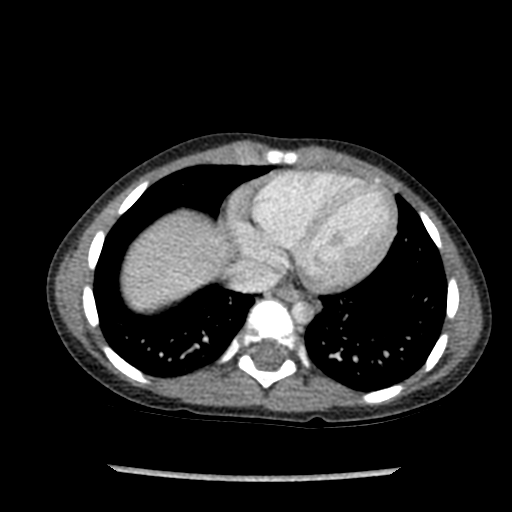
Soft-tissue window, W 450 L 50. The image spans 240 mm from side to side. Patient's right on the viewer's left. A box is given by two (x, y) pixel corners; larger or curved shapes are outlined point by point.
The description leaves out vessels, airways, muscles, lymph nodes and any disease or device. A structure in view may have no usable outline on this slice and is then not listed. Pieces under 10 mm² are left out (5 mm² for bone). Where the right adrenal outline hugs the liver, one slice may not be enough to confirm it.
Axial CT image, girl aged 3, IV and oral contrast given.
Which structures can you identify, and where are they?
[{"structure": "right lung", "location": ["outline (198, 165) (267, 166) (269, 170) (235, 187) (224, 198) (215, 216) (200, 209) (180, 206) (163, 213) (144, 227) (123, 254) (118, 270) (119, 295) (131, 312) (141, 316) (160, 314) (213, 284) (248, 294) (253, 303) (243, 324) (217, 358) (180, 374) (153, 375) (124, 359) (104, 337) (94, 297) (96, 265) (109, 231) (151, 185) (178, 170)"], "area": "about 34.0 cm² on this slice"},
{"structure": "liver", "location": ["outline (181, 209) (198, 212) (211, 220) (220, 218) (237, 254) (219, 274) (179, 297) (149, 309) (137, 309) (124, 296) (120, 284) (126, 254) (141, 233)"], "area": "about 17.3 cm² on this slice"},
{"structure": "heart", "location": ["outline (279, 169) (349, 172) (374, 180) (393, 194) (397, 218) (391, 242) (378, 264) (357, 283) (336, 292) (316, 293) (291, 270) (271, 286) (258, 291) (243, 291) (229, 285) (227, 273) (239, 255) (226, 221) (229, 198) (244, 184)"], "area": "about 38.6 cm² on this slice"},
{"structure": "spinal canal", "location": ["(250, 338)-(284, 368)"]},
{"structure": "esophagus", "location": ["(273, 287)-(296, 303)"]},
{"structure": "left lung", "location": ["outline (398, 196) (419, 216) (439, 253) (446, 281) (445, 315) (425, 361) (414, 372) (389, 385) (359, 390) (336, 380) (318, 367) (308, 353) (304, 337) (307, 327) (323, 308) (322, 298) (354, 287) (369, 276) (386, 256) (398, 232)"], "area": "about 33.4 cm² on this slice"},
{"structure": "skeleton", "location": ["(83, 287)-(97, 325)", "(88, 232)-(103, 267)", "outline (106, 348) (110, 349) (125, 362) (135, 368) (145, 381) (141, 382) (135, 380) (119, 370) (107, 356) (105, 351)", "(118, 183)-(146, 212)", "(223, 340)-(238, 361)", "outline (244, 355) (250, 358) (254, 367) (259, 371) (276, 372) (287, 360) (293, 362) (295, 370) (289, 375) (276, 380) (265, 387) (256, 378) (240, 367) (239, 361) (240, 358)", "(244, 300)-(293, 347)", "(267, 151)-(296, 162)", "(365, 386)-(400, 402)", "(421, 213)-(441, 246)", "(426, 335)-(446, 369)", "(447, 280)-(458, 316)"]},
{"structure": "outer skin contour", "location": ["outline (226, 132) (333, 139) (368, 148) (404, 169) (441, 204) (475, 255) (487, 287) (491, 311) (485, 347) (473, 368) (452, 391) (403, 413) (361, 421) (223, 417) (135, 403) (101, 384) (74, 359) (56, 330) (47, 299) (50, 265) (66, 234) (112, 184) (140, 164) (185, 141)"]}]